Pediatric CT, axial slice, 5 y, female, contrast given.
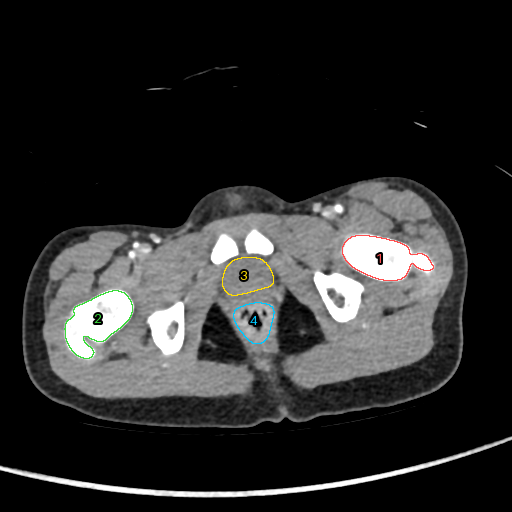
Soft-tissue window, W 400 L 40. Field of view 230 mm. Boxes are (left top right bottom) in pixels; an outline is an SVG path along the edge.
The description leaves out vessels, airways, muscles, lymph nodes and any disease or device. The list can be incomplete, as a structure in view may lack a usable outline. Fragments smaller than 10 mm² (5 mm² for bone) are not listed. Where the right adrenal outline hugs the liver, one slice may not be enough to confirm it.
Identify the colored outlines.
1: left proximal femur
2: right proximal femur
3: urinary bladder
4: rectum
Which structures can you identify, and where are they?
The urinary bladder is at (222 257 273 295). Rectum: (233 302 274 343). The uterus and cervix are at (236 292 262 303). Right proximal femur: outline M112 290L124 292L130 299L132 312L129 319L103 341H96L84 336V341L94 352L89 358L76 355L65 338L66 321L74 314L73 309L75 306Z. Left proximal femur: outline M355 235L376 236L400 242L408 247L411 254L422 253L426 255L433 268L423 270L412 263L406 275L397 280H383L367 275L352 267L342 254L344 242Z. Other bones: (148 302 184 355); (211 234 238 264); (245 230 273 254); (314 271 363 322). The outer skin contour is at outline M379 177L406 178L425 186L452 213L463 237L467 279L461 356L453 374L435 391L398 405L308 421L237 429H200L133 425L98 419L54 401L32 381L22 347L26 285L42 250L62 232L90 225H171L182 220L207 195L231 186H254L284 198L301 199L351 182Z.